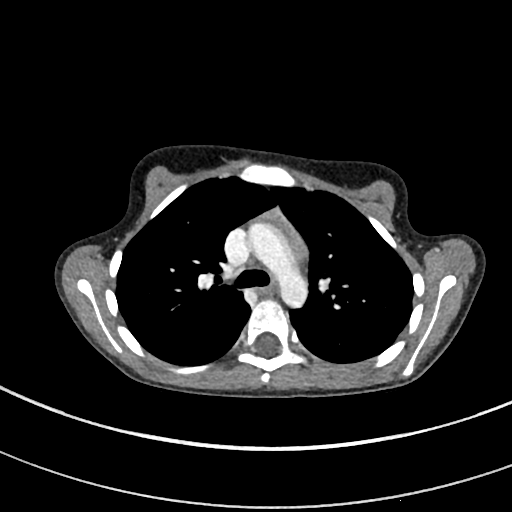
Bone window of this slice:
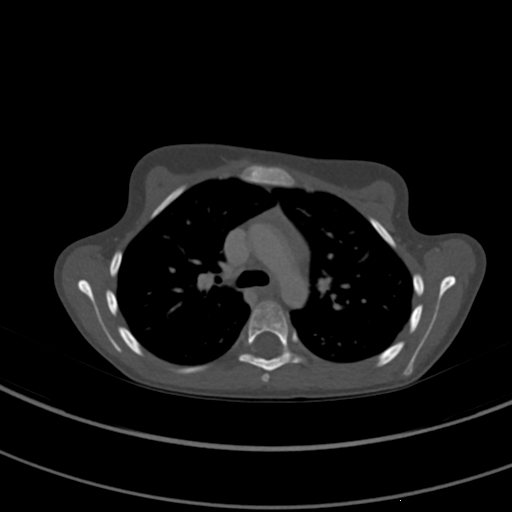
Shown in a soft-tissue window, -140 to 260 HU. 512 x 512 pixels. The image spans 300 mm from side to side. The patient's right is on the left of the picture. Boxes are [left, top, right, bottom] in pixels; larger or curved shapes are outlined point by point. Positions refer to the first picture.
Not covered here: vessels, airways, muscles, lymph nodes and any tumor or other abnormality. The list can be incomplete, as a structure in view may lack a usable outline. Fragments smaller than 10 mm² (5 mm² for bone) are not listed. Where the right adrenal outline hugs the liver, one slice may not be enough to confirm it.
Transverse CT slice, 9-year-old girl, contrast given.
Structures:
The spinal canal is at [254, 332, 280, 357]. The right lung is at outline 231,177 261,186 271,194 268,209 227,233 222,250 225,259 218,262 221,269 218,275 228,286 232,286 244,271 257,271 256,285 237,288 249,306 249,316 233,344 219,357 197,365 171,363 140,343 120,311 116,289 122,256 130,241 190,187 209,179 with a hole 208,271 216,275 215,283 207,291 200,291 196,285 197,276. Left lung: outline 279,187 324,191 341,198 369,222 407,267 413,287 409,318 392,343 376,355 348,363 329,361 311,352 298,337 290,312 301,308 308,298 310,251 302,235 277,204 with a hole 321,277 331,279 330,287 323,293 316,285. The thymus is at outline 277,206 280,212 303,240 308,251 308,256 305,260 301,261 296,258 289,237 275,223 261,219 255,220 248,224 247,223 251,219. Esophagus at [257, 286, 279, 299]. Bones: outline 81,279 86,280 91,286 101,320 111,337 121,349 120,352 112,345 102,328 91,300 78,289 77,282; [105, 290, 117, 315]; [109, 251, 121, 276]; outline 119,326 124,327 133,336 138,343 143,355 138,355 126,345 118,332; outline 180,186 185,187 176,197 154,216 151,217 152,212 162,201; [176, 366, 206, 373]; outline 266,301 274,302 281,309 286,318 288,328 287,348 291,353 303,359 297,363 285,363 271,371 238,359 241,354 247,353 268,360 279,356 283,351 283,346 279,338 271,331 263,331 259,333 250,344 247,342 248,324 253,309 261,302; [241, 165, 293, 185]; [292, 335, 297, 342]; outline 371,217 377,220 386,229 395,242 395,247 385,240 377,231 369,219; outline 400,341 402,341 404,345 399,353 391,361 381,366 376,365 378,362 378,357 388,348; outline 447,275 454,276 456,282 444,292 439,300 437,315 431,329 415,356 411,372 408,375 405,375 404,371 424,336 434,314 435,307 438,301 439,284 442,279; [409, 304, 422, 333]; [413, 274, 424, 296]. Skin surface: outline 184,144 217,144 308,158 380,164 402,180 407,193 409,218 418,230 433,235 460,234 475,241 484,257 481,282 460,328 432,366 413,383 383,393 341,398 260,399 159,391 136,382 105,358 81,333 60,299 55,281 56,264 69,246 109,228 122,216 128,202 132,174 145,156 163,147.